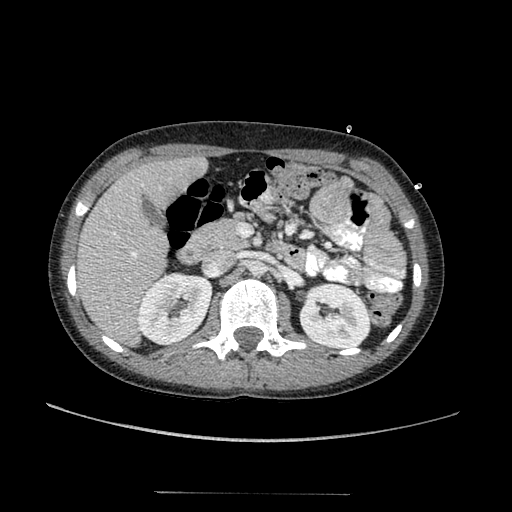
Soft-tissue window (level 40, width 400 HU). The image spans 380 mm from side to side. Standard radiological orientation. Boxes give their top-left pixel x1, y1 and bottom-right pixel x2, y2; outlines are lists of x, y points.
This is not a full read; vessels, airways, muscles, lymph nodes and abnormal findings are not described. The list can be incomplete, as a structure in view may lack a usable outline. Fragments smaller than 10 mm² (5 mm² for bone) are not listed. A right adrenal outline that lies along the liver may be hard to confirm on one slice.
Pediatric CT, axial slice, 15-year-old boy, with intravenous and oral contrast.
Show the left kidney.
Outline [324, 283, 348, 286, 365, 303, 369, 313, 369, 332, 357, 346, 329, 347, 313, 341, 305, 334, 300, 320, 305, 298, 311, 288].
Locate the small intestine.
At x1=238 y1=167 x2=289 y2=225; outline [340, 174, 347, 174, 359, 188, 376, 194, 391, 212, 391, 231, 405, 251, 406, 262, 405, 276, 398, 293, 353, 287, 324, 276, 307, 277, 304, 273, 307, 249, 311, 246, 334, 260, 347, 252, 320, 233, 310, 217, 314, 191, 335, 182].
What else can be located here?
Liver: outline [188, 156, 205, 158, 207, 169, 165, 209, 160, 208, 147, 192, 140, 194, 142, 215, 150, 225, 165, 234, 168, 254, 162, 270, 139, 298, 135, 309, 139, 343, 129, 347, 101, 331, 80, 299, 76, 276, 82, 228, 102, 195, 129, 170, 150, 161]
Right kidney: outline [172, 273, 205, 279, 211, 285, 211, 296, 201, 322, 190, 334, 173, 343, 160, 344, 141, 331, 138, 310, 149, 288, 161, 277]
Gallbladder: outline [144, 193, 148, 196, 149, 199, 165, 218, 166, 222, 163, 227, 159, 227, 151, 223, 147, 219, 141, 203, 141, 197]
Large intestine: outline [204, 176, 223, 190, 226, 207, 225, 215, 194, 227, 185, 241, 177, 249, 173, 249, 169, 238, 167, 210, 192, 184]; outline [268, 155, 277, 156, 305, 165, 317, 166, 333, 172, 335, 178, 317, 185, 311, 190, 309, 195, 303, 199, 284, 196, 281, 187, 273, 179, 264, 165, 264, 158]; x1=368 y1=292 x2=402 y2=327
Duodenum: outline [194, 232, 196, 238, 208, 250, 198, 260, 191, 263, 183, 263, 178, 259, 176, 252, 184, 246]; outline [271, 240, 277, 240, 303, 248, 305, 251, 305, 258, 302, 269, 300, 271, 286, 262, 283, 258, 282, 253, 267, 250, 266, 245]
Pancreas: x1=197 y1=219 x2=250 y2=249
Spinal canal: x1=234 y1=325 x2=263 y2=349
Bones: x1=67 y1=266 x2=76 y2=294; x1=76 y1=202 x2=87 y2=215; x1=102 y1=336 x2=122 y2=351; outline [248, 279, 261, 282, 273, 292, 276, 300, 276, 327, 279, 335, 290, 341, 302, 342, 305, 345, 303, 348, 289, 349, 277, 356, 267, 350, 258, 350, 257, 345, 264, 333, 254, 325, 240, 326, 234, 330, 233, 336, 238, 344, 237, 349, 230, 349, 223, 359, 219, 358, 210, 347, 194, 346, 210, 340, 219, 333, 221, 302, 225, 293, 239, 281]; x1=340 y1=348 x2=359 y2=355; x1=387 y1=325 x2=401 y2=342; x1=405 y1=220 x2=413 y2=227; x1=414 y1=264 x2=421 y2=285
Skin surface: outline [210, 120, 350, 132, 388, 154, 418, 187, 439, 234, 443, 287, 427, 331, 412, 352, 392, 371, 364, 387, 322, 399, 192, 399, 146, 391, 116, 379, 91, 362, 70, 338, 56, 311, 48, 277, 52, 233, 70, 189, 99, 154, 126, 136, 161, 126]